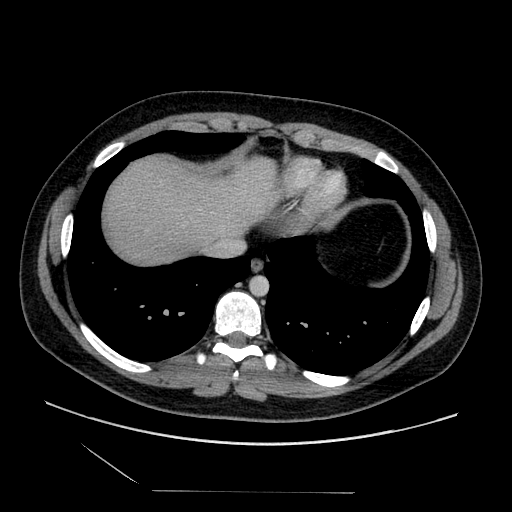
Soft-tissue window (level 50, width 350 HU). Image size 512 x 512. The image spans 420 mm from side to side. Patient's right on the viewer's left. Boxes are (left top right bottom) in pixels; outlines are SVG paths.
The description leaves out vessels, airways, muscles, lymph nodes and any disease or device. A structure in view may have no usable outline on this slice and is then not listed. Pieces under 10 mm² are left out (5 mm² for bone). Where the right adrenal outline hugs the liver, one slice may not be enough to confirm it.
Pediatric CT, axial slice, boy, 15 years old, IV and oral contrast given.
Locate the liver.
Outline M145 157L162 159L208 178H226L250 160L268 159L276 168L273 207L237 235L217 240L179 259L154 265L132 263L109 245L102 228V210L114 180L130 165Z; 91.6 cm².
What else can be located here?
- Right lung: outline M170 131L236 134L242 139L227 149H160L131 159L109 182L101 200L99 231L105 245L116 258L134 268L169 266L189 258L228 260L245 256L249 260V272L217 296L203 334L192 345L163 359L143 361L112 348L82 316L70 287L68 256L74 215L96 170L125 148L160 132Z with a hole M165 307L170 311L168 316L161 313Z; 117.5 cm²
- Spinal canal: outline M236 331L244 333L248 339L247 342L240 347H234L227 340L228 336Z
- Esophagus: outline M254 257H258L262 259L264 262L262 268L256 272L253 271L251 264V259Z; 1.1 cm²
- Left lung: outline M365 160L394 174L415 199L429 253L425 290L407 330L380 359L339 375L313 371L289 357L270 332L266 318L270 280L264 272V265L272 262L268 249L276 241L302 237L311 244L313 259L319 267L344 286L384 290L402 277L412 258L410 216L396 199L366 194L362 170Z with a hole M301 321H306L308 326H301Z; 107.3 cm²
- Heart: outline M291 154L314 156L321 159L331 169L342 167L345 170L349 183L347 197L341 204L327 212L315 225H305L299 221V208L302 200L299 195L286 197L277 195L276 184L280 165Z; 23.6 cm²
- Bones: outline M68 216L71 217L70 220L72 223L71 237L69 242V248L67 252L64 254L62 252L61 245V231L63 223Z; outline M82 326L87 328L106 346L120 356L133 362H136L138 364H143L147 366L149 369L146 371H131L115 364L101 354L89 342L82 331Z; outline M119 142L124 143L123 146L117 152L99 165H95L96 159L101 152L107 147Z; (198 355 204 363); outline M218 342L224 343L233 348H244L250 345H256L260 349L262 354L260 356L250 354L238 361H235L229 356L221 352H215L213 350L214 346Z; outline M231 292L243 293L249 296L256 303L259 309L258 333L249 335L240 329H237L222 335L216 330V309L218 303L224 296Z; (234 372 237 376); (266 355 275 369); outline M304 372H312L327 376L341 377L347 380L340 385L324 386L308 378L304 374Z; outline M380 152L388 155L391 158L397 167V171H392L378 164L375 161Z; outline M426 298L429 300L428 310L418 328L412 333V321L420 305Z; outline M425 212V216L427 217L428 214L431 217L435 227L436 241L433 250L430 248L426 236V230L424 226Z
- Skin surface: outline M185 90L249 92L345 106L390 123L427 153L459 199L475 235L481 260L482 285L477 316L465 345L447 369L400 397L354 415L294 425H265L180 417L135 405L78 375L35 340L22 311L19 269L24 231L38 193L67 154L107 118L146 98Z